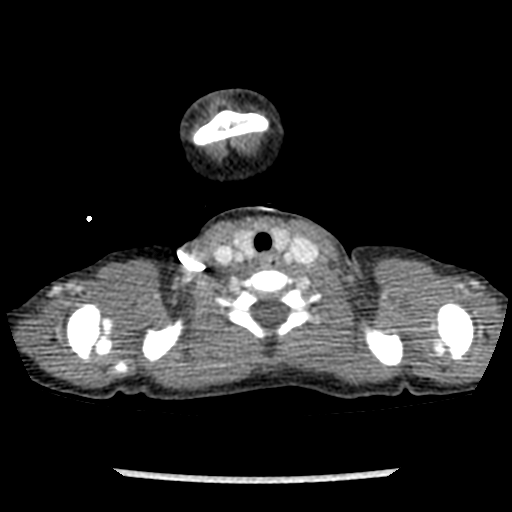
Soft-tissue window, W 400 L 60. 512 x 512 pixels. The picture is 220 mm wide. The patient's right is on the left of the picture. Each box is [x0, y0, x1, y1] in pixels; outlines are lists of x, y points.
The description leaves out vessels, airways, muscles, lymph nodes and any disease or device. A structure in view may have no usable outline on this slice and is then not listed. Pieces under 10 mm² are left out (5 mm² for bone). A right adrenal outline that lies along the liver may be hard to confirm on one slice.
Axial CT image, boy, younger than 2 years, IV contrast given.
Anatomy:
| Organ or tissue | Where |
|---|---|
| Spinal canal | [254, 300, 286, 329] |
| Esophagus | [260, 253, 279, 268] |
| Bones | [67, 304, 110, 359]; [102, 319, 111, 334]; [116, 361, 128, 373]; outline 178,321 180,323 181,328 174,344 157,359 150,360 146,357 144,355 143,346 148,331 159,331 168,326 174,325; outline 224,110 237,113 259,114 267,121 267,127 262,131 248,132 205,144 197,144 193,139 194,134 217,114; outline 244,291 251,294 256,299 249,306 247,311 250,317 262,330 263,335 261,337 255,335 247,328 232,321 230,319 229,313 233,309 233,307 231,305 222,305 217,301 218,298 221,298 231,303; [243, 271, 291, 291]; outline 296,289 300,291 300,296 306,303 303,309 309,315 309,317 298,326 294,326 281,335 278,332 278,330 287,321 290,314 295,311 285,303 282,300 282,298 291,290; [308, 294, 320, 301]; [366, 330, 402, 365]; [435, 303, 473, 359] |
| Skin surface | outline 245,202 264,202 305,217 350,245 409,248 470,270 487,280 502,295 506,307 493,350 478,380 468,390 451,395 343,399 305,389 272,388 193,400 158,400 139,396 87,398 65,395 45,388 32,376 12,330 13,314 24,301 54,280 113,252 135,246 181,242 216,214; outline 225,89 245,89 262,95 276,109 282,125 281,147 274,161 256,177 242,182 216,181 199,173 188,161 180,138 180,127 187,110 200,98 |